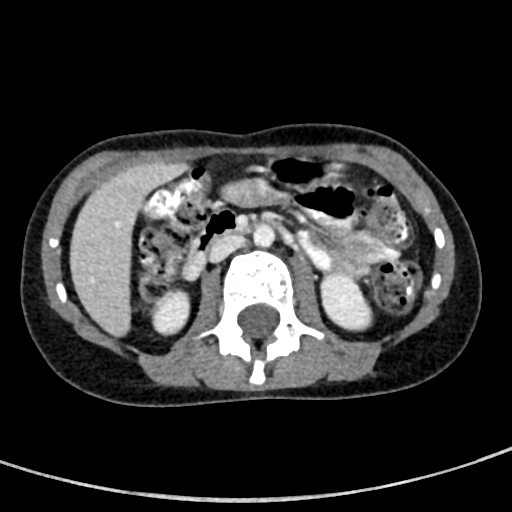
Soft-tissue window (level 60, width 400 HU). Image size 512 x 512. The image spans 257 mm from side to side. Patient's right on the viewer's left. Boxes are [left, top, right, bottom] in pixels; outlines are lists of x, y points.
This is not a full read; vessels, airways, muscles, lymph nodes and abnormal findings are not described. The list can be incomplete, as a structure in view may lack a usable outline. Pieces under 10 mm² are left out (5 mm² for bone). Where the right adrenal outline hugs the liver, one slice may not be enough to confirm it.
CT, axial slice, 9 y, girl, contrast given.
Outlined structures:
Liver: outline 178,161 186,162 190,167 150,191 135,217 130,256 130,325 123,336 117,337 91,316 74,286 70,247 76,220 89,196 116,172 139,163
Large intestine: outline 197,164 205,164 209,171 208,215 189,241 173,288 155,305 149,317 140,316 133,310 133,300 137,290 140,233 145,225 140,210 142,204 152,191; outline 384,181 393,187 397,200 413,230 413,241 404,249 397,249 382,241 359,225 357,221 363,188; outline 394,259 414,262 420,267 422,273 421,286 410,309 404,314 391,314 383,311 376,303 371,290 370,270 380,262
Right kidney: outline 180,289 183,289 187,292 189,299 189,313 187,320 182,328 176,333 169,335 158,333 154,329 152,324 153,312 157,305 164,298 173,291
Duodenum: outline 224,207 229,207 235,211 235,221 240,227 244,227 257,219 275,220 290,232 293,241 288,244 284,243 278,231 267,223 259,224 248,234 228,233 220,235 212,241 207,253 206,262 196,278 192,281 184,279 181,274 181,268 193,237 203,227 212,213
Small intestine: outline 256,176 290,192 331,179 349,182 357,194 357,224 402,255 378,261 359,279 341,270 318,269 299,245 296,232 299,229 309,230 328,244 330,238 304,212 281,204 236,207 218,193 218,187 225,182
Stomach: outline 286,156 306,157 319,160 326,164 331,173 329,177 323,181 309,187 287,189 275,183 270,178 268,172 272,160 278,157
Left kidney: outline 331,271 346,274 357,284 369,304 372,313 372,320 367,328 363,330 347,329 336,324 326,313 322,301 321,286 324,276
Skeleton: [50, 240, 55, 245]; [56, 283, 66, 301]; outline 253,252 274,255 285,265 291,280 294,314 305,326 321,332 321,339 302,333 296,350 268,360 267,346 277,339 274,332 280,322 280,313 265,302 247,305 236,318 242,331 240,337 249,346 248,361 238,355 222,354 219,338 214,333 201,335 212,330 222,318 224,281 232,260 236,256; [250, 360, 265, 384]; [432, 274, 440, 288]; [434, 228, 444, 247]
Outer skin contour: outline 295,123 348,124 385,134 417,156 450,192 471,230 482,283 477,322 458,357 440,373 413,387 347,399 256,399 143,407 100,399 62,379 36,347 26,325 20,297 26,229 38,199 54,176 86,148 122,134 177,128 238,133